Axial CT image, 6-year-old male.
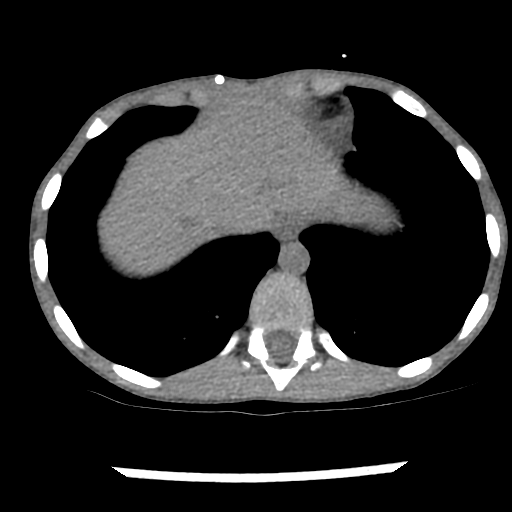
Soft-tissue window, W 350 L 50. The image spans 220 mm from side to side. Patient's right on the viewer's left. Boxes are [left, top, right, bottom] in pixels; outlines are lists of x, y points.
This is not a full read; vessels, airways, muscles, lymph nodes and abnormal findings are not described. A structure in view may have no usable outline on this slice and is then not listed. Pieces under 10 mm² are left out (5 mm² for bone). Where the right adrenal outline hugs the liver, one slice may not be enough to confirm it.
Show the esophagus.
At [277, 223, 296, 240].
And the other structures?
Right lung: outline 145,106 189,106 196,111 180,131 146,139 123,158 109,193 95,215 95,245 101,263 122,280 147,282 173,270 207,244 223,238 266,232 279,245 275,262 251,292 245,320 231,332 227,342 212,357 168,375 143,373 92,348 80,336 48,276 48,213 60,191 62,179 93,138 127,112
Liver: outline 248,96 275,98 298,110 317,140 337,161 340,173 380,195 384,201 383,209 346,225 320,215 299,214 261,231 216,237 148,277 129,278 112,269 101,252 97,220 126,158 151,140 185,132 200,113 215,102
Spinal canal: [266, 329, 296, 361]
Left lung: outline 351,86 376,90 410,114 422,118 455,151 473,179 485,217 489,260 479,294 457,332 444,345 402,365 380,365 345,353 316,320 306,279 312,258 300,239 305,230 313,226 334,226 366,238 389,240 403,234 406,227 406,213 402,206 389,193 355,175 346,166 347,157 358,150 353,139 356,114 346,93
Heart: [318, 116, 351, 150]
Stomach: outline 387,203 391,204 397,213 398,224 394,230 380,233 366,229 358,225 359,222 380,214 385,209
Bones: [34, 239, 47, 280]; [41, 174, 60, 209]; [54, 306, 82, 347]; [87, 118, 106, 137]; [113, 365, 159, 388]; [222, 338, 236, 353]; outline 255,328 261,328 263,330 262,339 268,354 265,363 268,366 276,369 293,368 298,364 298,362 293,358 293,355 302,330 308,331 310,333 310,341 314,354 306,359 295,374 280,390 276,388 273,380 261,361 248,351 250,336; [311, 363, 319, 369]; [320, 334, 346, 360]; [394, 91, 425, 116]; [398, 358, 431, 377]; [457, 146, 480, 178]; [460, 294, 488, 338]; [486, 214, 500, 255]
Skin surface: outline 306,68 343,70 408,90 477,157 510,223 510,254 501,269 493,305 485,322 471,340 426,381 403,391 357,401 313,405 297,402 188,405 148,399 115,385 87,365 58,336 38,296 32,271 32,220 36,198 44,181 68,153 88,121 120,98 194,76 213,75 220,83 227,76 250,79